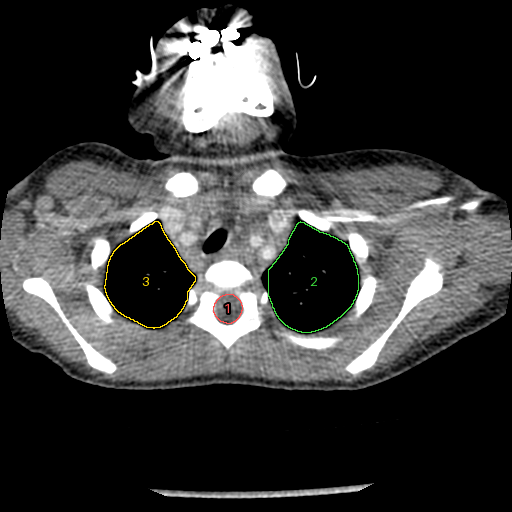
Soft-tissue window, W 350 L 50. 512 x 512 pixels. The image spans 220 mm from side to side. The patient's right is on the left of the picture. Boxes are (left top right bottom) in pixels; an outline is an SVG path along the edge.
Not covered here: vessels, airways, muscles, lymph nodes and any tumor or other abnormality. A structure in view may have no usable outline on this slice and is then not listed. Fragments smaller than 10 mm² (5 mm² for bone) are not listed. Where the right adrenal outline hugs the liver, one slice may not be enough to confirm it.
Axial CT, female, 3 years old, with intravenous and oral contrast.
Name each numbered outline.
1: vertebral canal
2: left lung
3: right lung
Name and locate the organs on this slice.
| Label | Position |
|---|---|
| Right lung | outline M154 221L160 223L178 255L195 276V281L177 316L153 328L118 312L109 301L104 285L113 251Z |
| Vertebral canal | outline M225 294H233L240 300L242 305V310L239 317L231 323L220 321L213 312V306L216 300L220 296Z |
| Left lung | outline M300 221L347 244L358 274V290L351 306L326 327L311 332L297 331L285 325L276 315L268 296V269Z |
| Bone | outline M30 278H41L47 282L65 318L87 343L115 366V369L112 372L109 373L103 371L89 364L80 344L57 311L43 298L24 289V281Z; (86 285 111 322); (91 239 109 268); (130 212 157 231); outline M178 173H188L196 180L197 189L194 193L183 197H177L170 190L167 189L166 184L168 180Z; outline M200 28L215 30L219 34L216 43L208 49L210 56L220 54L226 60V42L247 50L249 68L260 77L271 96L269 114L257 115L227 109L201 131H192L186 126V95L188 84L193 78L190 66L200 59L192 56L189 45L201 40Z; (190 292 195 301); outline M204 292H212L218 296L214 301L212 311L214 317L224 325L235 323L244 312L242 301L239 296L240 294L248 292L254 294L256 296V306L260 322L259 325L255 329L241 335L226 347L213 334L190 321L200 305V297Z; outline M224 260L236 261L249 272L251 278L245 280L238 286L228 288L218 287L213 282L207 280L205 275L208 269L212 265Z; (222 27 239 39); outline M268 170H273L277 172L285 182V185L280 192L273 196L260 195L253 188L254 182Z; (289 336 335 348); (298 210 327 229); outline M427 259L439 266L438 272L442 277L440 289L434 294L420 300L402 318L387 337L372 365L356 373H352L346 369L349 364L361 355L389 328L399 315L408 289L412 281L425 267Z; (348 233 368 258); (356 277 376 315) |
| Body surface (skin) | outline M225 5L238 9L277 51L293 98L294 141L301 151L319 154L379 148L418 154L461 174L506 204L510 209L511 230L510 303L499 317L395 377L368 387L343 391H300L245 385L157 390L102 387L72 377L17 339L1 305L0 238L4 211L1 207L6 198L27 174L69 146L95 142L132 152L141 151L145 144L130 121L129 104L136 80L156 43L184 17Z |